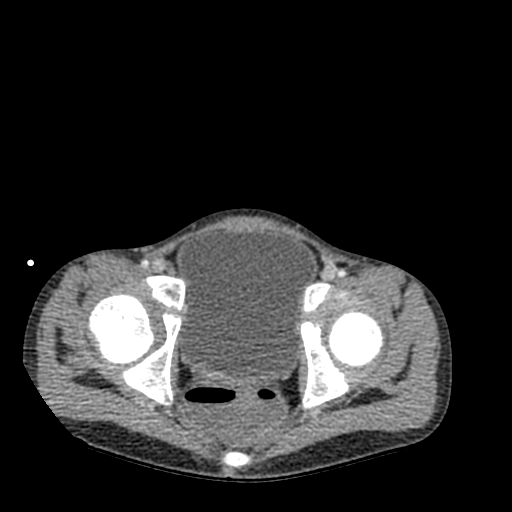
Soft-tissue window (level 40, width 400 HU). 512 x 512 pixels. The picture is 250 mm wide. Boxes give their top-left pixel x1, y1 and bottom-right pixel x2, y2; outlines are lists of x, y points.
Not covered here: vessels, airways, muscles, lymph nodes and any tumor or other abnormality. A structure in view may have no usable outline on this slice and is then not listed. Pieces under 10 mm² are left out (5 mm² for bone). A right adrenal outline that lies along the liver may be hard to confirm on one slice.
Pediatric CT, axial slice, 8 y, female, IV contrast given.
On this slice:
Bladder at outline [223, 228, 236, 232, 284, 234, 305, 243, 315, 256, 316, 275, 303, 291, 300, 301, 298, 358, 286, 377, 233, 377, 189, 365, 180, 359, 177, 342, 186, 315, 187, 285, 178, 267, 177, 251, 181, 243, 194, 236]. Rectum: outline [196, 381, 275, 384, 285, 396, 287, 417, 265, 441, 252, 447, 231, 447, 198, 427, 180, 409, 182, 390]. Upper right femur: outline [116, 295, 131, 296, 139, 300, 147, 314, 153, 333, 150, 346, 139, 357, 126, 363, 109, 363, 103, 360, 87, 333, 88, 321, 96, 306, 105, 298]. Upper left femur: x1=330 y1=313 x2=381 y2=365. The remaining bones are at outline [164, 314, 171, 314, 180, 319, 170, 361, 169, 384, 172, 392, 172, 400, 169, 404, 165, 405, 128, 385, 123, 377, 124, 371, 143, 361, 165, 343, 167, 332, 163, 319]; x1=146 y1=276 x2=184 y2=309; x1=225 y1=452 x2=248 y2=465; outline [304, 322, 310, 322, 314, 327, 318, 326, 320, 328, 320, 345, 326, 351, 334, 366, 344, 374, 344, 381, 348, 386, 347, 390, 342, 394, 310, 407, 305, 407, 303, 404, 308, 374, 307, 358, 301, 335, 301, 325]; x1=304 y1=283 x2=329 y2=311. The body surface (skin) is at outline [236, 208, 262, 209, 285, 216, 340, 248, 405, 270, 432, 293, 449, 331, 452, 376, 447, 409, 428, 436, 406, 449, 327, 471, 276, 481, 237, 482, 178, 475, 119, 459, 90, 447, 63, 424, 34, 383, 23, 353, 28, 318, 45, 283, 62, 266, 85, 254, 149, 244, 204, 216].